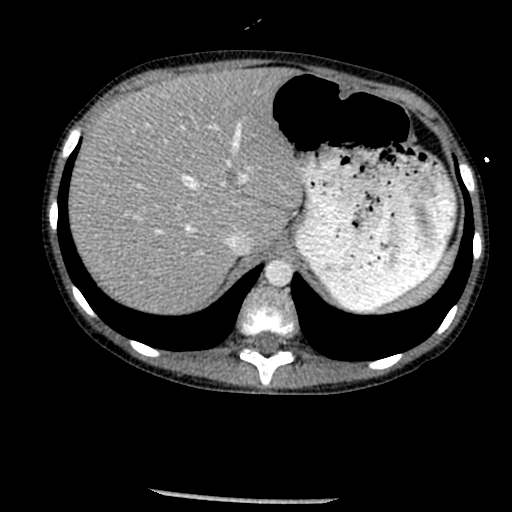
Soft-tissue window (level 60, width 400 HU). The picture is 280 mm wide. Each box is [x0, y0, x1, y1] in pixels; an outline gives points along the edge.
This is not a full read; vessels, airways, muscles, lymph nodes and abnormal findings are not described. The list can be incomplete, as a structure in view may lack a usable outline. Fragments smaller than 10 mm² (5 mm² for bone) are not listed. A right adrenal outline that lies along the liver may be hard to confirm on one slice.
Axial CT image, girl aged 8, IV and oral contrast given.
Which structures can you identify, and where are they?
[{"structure": "spinal canal", "location": ["outline 262,333 270,333 275,338 277,346 273,352 263,353 258,349 257,338"]},
{"structure": "right lung", "location": ["outline 71,156 73,164 65,203 69,234 75,252 95,286 116,304 152,316 190,316 210,307 250,271 259,268 257,278 241,301 231,329 221,341 205,349 156,347 120,333 92,308 68,272 58,238 58,194"]},
{"structure": "left lung", "location": ["outline 467,201 473,220 471,266 467,279 457,300 422,341 376,359 337,359 321,353 312,345 302,330 292,296 295,275 326,305 352,316 387,316 418,308 439,292 454,269 464,235"]},
{"structure": "liver", "location": ["outline 260,67 300,71 276,88 271,103 273,119 287,141 302,189 301,200 290,221 271,241 239,257 215,293 196,309 177,314 154,313 114,299 91,275 76,247 70,226 70,181 84,133 108,106 145,86 202,72"]},
{"structure": "spleen", "location": ["outline 454,245 457,246 457,251 451,269 440,287 427,300 417,305 390,313 383,308 385,305 393,302 422,284 432,274 445,254"]},
{"structure": "stomach", "location": ["outline 302,73 315,74 400,104 411,123 411,141 441,162 455,192 457,211 453,230 445,251 432,270 414,286 370,312 354,312 338,303 327,292 293,240 306,192 290,142 276,121 273,104 284,83"]},
{"structure": "bones", "location": ["[49, 203, 57, 228]", "[63, 130, 79, 156]", "[73, 288, 93, 314]", "[131, 341, 157, 356]", "outline 245,350 249,350 250,352 255,351 266,359 275,356 280,352 289,352 293,359 288,363 279,365 273,371 269,382 267,384 264,384 260,379 258,368 253,363 246,361 240,357 240,354", "outline 258,311 263,312 266,316 269,317 277,316 280,320 280,327 291,324 291,329 288,329 284,333 281,331 272,331 270,329 263,329 253,334 247,332 245,330 244,324 251,325 254,322 252,316 254,316", "[370, 354, 400, 369]", "[438, 306, 456, 332]", "[460, 164, 473, 190]", "[473, 233, 481, 257]"]},
{"structure": "skin surface", "location": ["outline 231,49 310,54 391,74 430,96 461,138 475,164 483,192 487,222 485,272 473,307 456,338 441,353 409,373 372,387 327,395 262,395 199,389 157,377 117,357 89,336 68,309 48,260 42,229 48,171 62,133 94,94 134,66 167,56"]}]